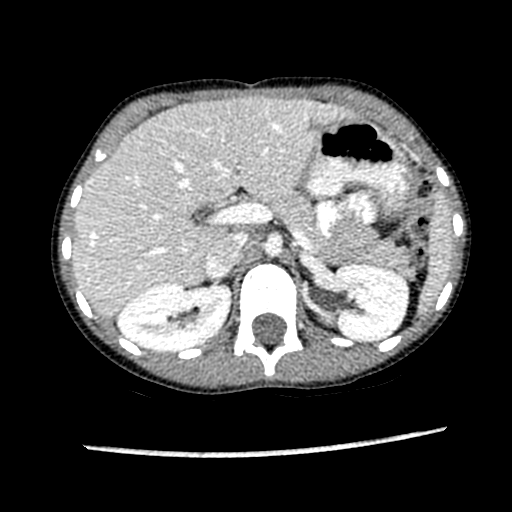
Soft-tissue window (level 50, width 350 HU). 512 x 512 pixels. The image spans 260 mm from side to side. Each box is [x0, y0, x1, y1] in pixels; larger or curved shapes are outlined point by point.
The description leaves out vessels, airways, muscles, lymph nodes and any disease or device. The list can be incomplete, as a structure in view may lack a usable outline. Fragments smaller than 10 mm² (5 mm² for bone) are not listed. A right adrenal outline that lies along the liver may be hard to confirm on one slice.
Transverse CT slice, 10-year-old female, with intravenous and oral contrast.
On this slice:
Liver: outline 228,97 311,99 351,108 362,116 326,125 318,132 302,176 276,216 247,231 230,231 218,237 205,252 200,282 192,286 174,282 152,285 132,297 113,318 103,319 84,295 73,264 75,216 86,182 122,139 147,118 180,104; about 90.0 cm² on this slice
Right kidney: outline 223,284 231,291 230,308 220,330 204,343 176,351 155,351 132,342 118,327 118,316 128,304 156,286 177,285 187,291; about 15.4 cm² on this slice
Spinal canal: [254, 315, 284, 341]
Pancreas: outline 294,193 299,193 303,195 311,205 315,223 322,236 325,246 325,258 320,255 309,237 302,229 294,225 285,224 283,222 286,204 289,198; outline 383,239 392,239 397,247 405,247 408,250 410,256 409,264 413,267 415,273 414,279 409,279 387,266 359,259 365,255 380,240; about 6.3 cm² on this slice
Stomach: outline 357,120 381,126 405,156 410,182 404,208 397,215 379,215 374,194 362,185 348,185 334,197 312,197 304,191 309,163 322,133 332,126; about 17.7 cm² on this slice
Small intestine: outline 356,189 365,189 373,196 375,220 372,226 378,239 362,252 341,263 329,263 326,261 328,248 316,219 315,204 332,200; about 8.9 cm² on this slice
Left kidney: outline 351,264 386,268 401,276 407,283 409,297 405,315 391,335 378,341 353,340 341,333 337,323 328,327 316,318 318,311 322,309 334,312 354,307 344,302 345,293 338,289 335,282 336,270; about 12.9 cm² on this slice
Large intestine: [406, 163, 433, 267]; about 5.4 cm² on this slice
Spleen: outline 437,186 443,190 447,200 452,230 452,254 447,276 441,290 427,310 418,315 418,299 428,271 433,202; about 6.2 cm² on this slice
Skeleton: [62, 238, 71, 257]; [71, 186, 81, 206]; [76, 292, 91, 316]; [96, 150, 105, 161]; [120, 338, 140, 355]; [180, 348, 200, 359]; outline 265,264 282,269 289,278 293,287 296,336 301,345 300,349 283,354 275,363 273,373 270,375 265,373 264,365 257,355 245,350 237,355 234,350 240,326 240,295 244,278 256,266 with a hole 266,311 281,316 287,324 284,344 271,354 252,344 254,340 251,329 252,320; [332, 338, 351, 345]; [379, 336, 399, 351]; [436, 168, 448, 185]; [436, 283, 451, 309]; [453, 214, 462, 235]
Outer skin contour: outline 281,76 328,76 368,84 401,106 435,143 461,184 470,216 470,254 459,295 442,324 416,350 394,365 346,385 197,395 137,377 112,362 86,339 58,292 52,271 51,235 62,188 106,116 135,92 159,84 193,79 249,82